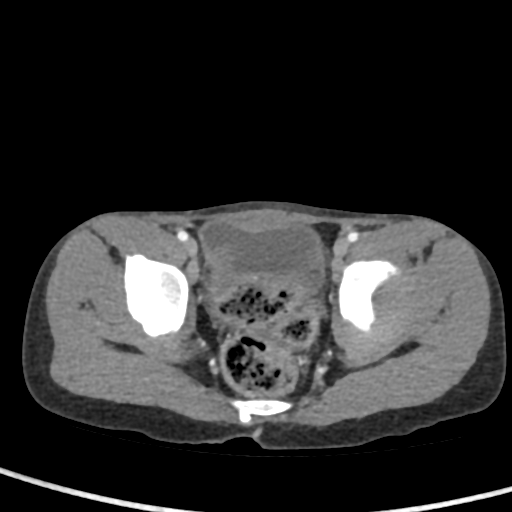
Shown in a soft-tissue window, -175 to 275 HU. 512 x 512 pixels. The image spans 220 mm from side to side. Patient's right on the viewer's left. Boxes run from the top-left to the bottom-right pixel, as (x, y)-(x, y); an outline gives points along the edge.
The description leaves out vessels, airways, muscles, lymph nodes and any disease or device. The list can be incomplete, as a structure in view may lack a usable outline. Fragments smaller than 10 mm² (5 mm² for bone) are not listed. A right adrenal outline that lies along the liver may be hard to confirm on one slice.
Transverse CT slice, boy aged 5, with contrast.
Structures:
- Bladder: outline (214, 219) (252, 229) (283, 224) (306, 226) (318, 238) (319, 260) (307, 273) (293, 277) (234, 276) (228, 263) (211, 253) (200, 241) (200, 229)
- Large bowel: outline (237, 279) (296, 281) (303, 286) (306, 295) (290, 311) (262, 327) (235, 328) (225, 324) (216, 316) (212, 303) (224, 286); outline (316, 299) (322, 301) (324, 309) (315, 339) (309, 346) (303, 349) (295, 349) (273, 337) (273, 329) (282, 320)
- Rectum: outline (244, 331) (267, 338) (283, 346) (293, 355) (298, 373) (295, 385) (287, 394) (271, 398) (249, 397) (236, 393) (228, 386) (220, 367) (220, 349) (226, 340)
- Bone: outline (136, 254) (149, 260) (172, 265) (185, 277) (188, 288) (186, 310) (183, 322) (176, 331) (151, 336) (130, 313) (126, 300) (124, 274) (126, 257); outline (252, 400) (276, 400) (290, 405) (283, 411) (273, 414) (261, 415) (251, 413) (249, 415) (250, 419) (247, 422) (243, 422) (240, 419) (239, 409) (233, 403) (236, 401) (246, 402); outline (375, 260) (386, 261) (396, 269) (395, 273) (391, 273) (373, 290) (370, 301) (374, 319) (369, 329) (364, 331) (342, 316) (340, 312) (339, 289) (346, 267) (354, 262)
- Body surface (skin): outline (256, 200) (422, 216) (448, 226) (471, 242) (495, 273) (510, 329) (510, 339) (506, 336) (510, 369) (495, 398) (474, 413) (412, 433) (354, 447) (304, 450) (274, 450) (239, 440) (209, 445) (164, 442) (62, 417) (34, 398) (22, 365) (26, 309) (42, 263) (65, 234) (86, 220) (109, 212) (187, 210)